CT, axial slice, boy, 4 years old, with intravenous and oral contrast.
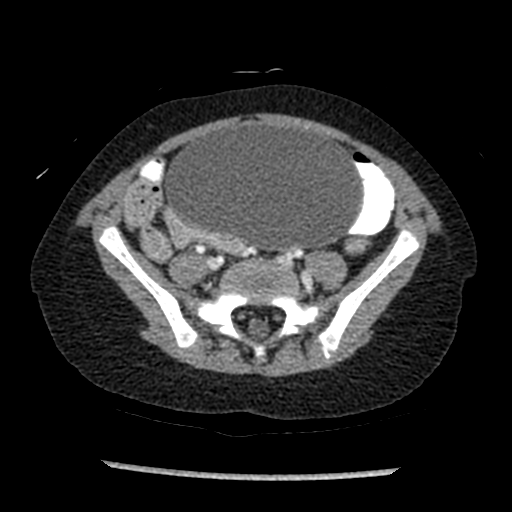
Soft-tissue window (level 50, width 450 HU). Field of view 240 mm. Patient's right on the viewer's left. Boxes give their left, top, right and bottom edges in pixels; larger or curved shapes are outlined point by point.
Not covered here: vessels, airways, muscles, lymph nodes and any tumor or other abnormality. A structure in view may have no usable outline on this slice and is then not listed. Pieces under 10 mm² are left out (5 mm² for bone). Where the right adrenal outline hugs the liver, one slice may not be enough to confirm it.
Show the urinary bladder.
Outline (255, 125) (278, 126) (322, 136) (335, 142) (351, 157) (361, 177) (363, 202) (357, 218) (347, 230) (308, 247) (268, 248) (232, 234) (199, 227) (172, 210) (166, 198) (165, 183) (176, 156) (209, 136); 42.2 cm².
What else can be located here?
- Large intestine: outline (137, 178) (143, 178) (152, 184) (159, 184) (161, 186) (162, 200) (154, 212) (151, 222) (158, 231) (170, 240) (172, 255) (165, 262) (157, 261) (146, 254) (142, 247) (141, 229) (139, 226) (129, 229) (126, 225) (126, 194) (131, 184); outline (164, 204) (176, 218) (187, 225) (240, 240) (248, 248) (248, 254) (242, 257) (230, 255) (195, 241) (192, 241) (183, 247) (177, 246) (164, 217); left=344, top=235, right=368, bottom=253; 9.4 cm²
- Small intestine: left=139, top=157, right=165, bottom=181; outline (355, 150) (360, 150) (364, 153) (381, 170) (393, 191) (393, 210) (391, 215) (384, 227) (372, 234) (348, 233) (359, 219) (365, 201) (363, 176) (353, 157); 5.7 cm²
- Bones: outline (110, 227) (116, 229) (126, 249) (141, 269) (176, 300) (181, 316) (196, 334) (194, 341) (190, 345) (186, 347) (178, 345) (172, 327) (154, 296) (133, 273) (100, 242) (99, 239) (104, 230); outline (233, 293) (238, 294) (247, 299) (245, 303) (236, 306) (230, 312) (230, 319) (238, 337) (235, 337) (227, 333) (223, 333) (219, 329) (221, 326) (220, 324) (211, 323) (202, 318) (198, 314) (198, 309) (203, 303) (212, 304) (216, 302) (220, 296) (224, 294); left=255, top=346, right=263, bottom=355; outline (278, 297) (293, 298) (296, 304) (304, 310) (310, 307) (315, 307) (317, 308) (317, 314) (310, 322) (303, 325) (296, 324) (296, 332) (280, 334) (286, 319) (286, 312) (282, 307) (272, 303) (272, 300); outline (403, 230) (409, 232) (415, 238) (418, 243) (417, 248) (389, 271) (363, 298) (344, 328) (337, 347) (334, 350) (329, 349) (327, 351) (329, 357) (326, 357) (319, 336) (332, 322) (343, 299) (358, 288) (383, 263)
- Skin surface: outline (268, 83) (316, 88) (367, 108) (399, 132) (447, 185) (467, 220) (476, 248) (475, 271) (465, 292) (448, 350) (432, 373) (402, 399) (379, 409) (333, 419) (286, 421) (246, 413) (186, 413) (141, 403) (98, 387) (59, 351) (32, 289) (32, 261) (48, 225) (95, 155) (120, 130) (150, 108) (178, 98)